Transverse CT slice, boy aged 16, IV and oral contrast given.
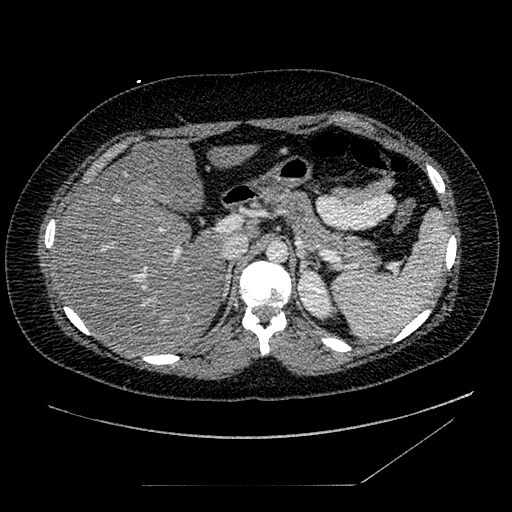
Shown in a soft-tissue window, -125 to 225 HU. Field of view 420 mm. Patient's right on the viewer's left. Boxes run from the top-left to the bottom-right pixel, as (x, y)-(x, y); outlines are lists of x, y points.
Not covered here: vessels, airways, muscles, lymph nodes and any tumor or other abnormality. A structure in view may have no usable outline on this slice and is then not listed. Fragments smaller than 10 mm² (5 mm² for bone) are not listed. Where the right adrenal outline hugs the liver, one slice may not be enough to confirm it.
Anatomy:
Liver at outline (160, 141) (182, 142) (192, 152) (203, 201) (196, 211) (183, 216) (195, 235) (227, 218) (246, 222) (256, 233) (240, 253) (226, 260) (219, 302) (206, 327) (176, 349) (146, 353) (127, 349) (101, 337) (76, 312) (62, 286) (55, 236) (63, 212) (84, 188) (136, 146); (207, 144)-(259, 170). Right adrenal gland: outline (230, 260) (232, 261) (233, 265) (230, 275) (228, 294) (223, 305) (221, 301) (225, 288). The duodenum is at (222, 183)-(257, 206). Spinal canal: (254, 305)-(272, 320). The stomach is at (263, 156)-(311, 193). Pancreas at outline (298, 191) (305, 194) (316, 220) (322, 227) (337, 234) (354, 236) (371, 242) (379, 253) (380, 261) (374, 265) (354, 264) (335, 251) (302, 235) (290, 219) (276, 208) (274, 203) (276, 196). Left adrenal gland: outline (298, 247) (302, 248) (310, 255) (314, 260) (316, 267) (306, 266) (303, 271) (300, 272) (300, 264) (302, 262) (302, 259) (296, 252) (296, 249). Left kidney at (297, 270)-(331, 319). The large intestine is at outline (328, 128) (336, 128) (368, 137) (387, 150) (404, 154) (409, 158) (411, 168) (409, 171) (400, 174) (381, 175) (362, 169) (347, 158) (320, 159) (311, 152) (309, 143) (317, 133); (393, 197)-(415, 235). The small intestine is at outline (383, 178) (393, 179) (389, 192) (395, 203) (391, 211) (377, 225) (359, 231) (345, 231) (332, 227) (319, 216) (315, 201) (331, 187) (340, 185) (358, 188). Spleen at outline (435, 207) (445, 217) (447, 238) (441, 276) (432, 297) (397, 330) (376, 339) (364, 336) (336, 305) (332, 295) (333, 281) (349, 271) (397, 276) (416, 244) (424, 216). Bones at (45, 221)-(55, 246); outline (66, 307) (72, 310) (82, 321) (87, 329) (87, 333) (79, 329) (70, 320) (64, 310); (144, 354)-(177, 364); outline (255, 262) (277, 264) (287, 273) (291, 284) (291, 290) (281, 305) (279, 303) (283, 300) (282, 294) (273, 289) (268, 297) (261, 299) (251, 308) (251, 313) (258, 320) (257, 323) (265, 329) (271, 324) (275, 316) (283, 314) (285, 317) (285, 326) (268, 338) (269, 350) (266, 353) (261, 351) (256, 334) (247, 329) (242, 322) (248, 305) (243, 297) (246, 292) (240, 283) (240, 277) (243, 271); (323, 338)-(349, 351); outline (426, 310) (429, 313) (421, 324) (406, 336) (396, 341) (395, 338) (401, 331) (419, 314); outline (428, 167) (431, 167) (435, 170) (440, 176) (444, 186) (442, 191) (437, 190) (434, 186) (428, 173); (446, 237)-(455, 267). The skin surface is at outline (276, 68) (328, 70) (387, 86) (424, 110) (471, 159) (487, 187) (495, 210) (499, 259) (491, 298) (470, 337) (442, 361) (384, 385) (332, 397) (274, 403) (191, 403) (142, 397) (72, 373) (39, 353) (22, 332) (12, 310) (3, 258) (8, 227) (18, 198) (45, 156) (85, 114) (105, 100) (140, 84) (189, 74) (235, 74).